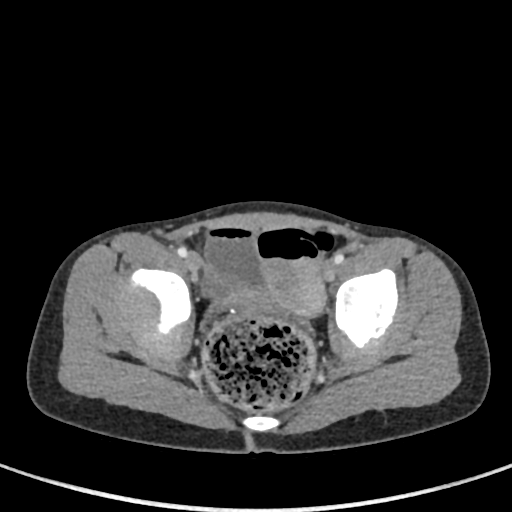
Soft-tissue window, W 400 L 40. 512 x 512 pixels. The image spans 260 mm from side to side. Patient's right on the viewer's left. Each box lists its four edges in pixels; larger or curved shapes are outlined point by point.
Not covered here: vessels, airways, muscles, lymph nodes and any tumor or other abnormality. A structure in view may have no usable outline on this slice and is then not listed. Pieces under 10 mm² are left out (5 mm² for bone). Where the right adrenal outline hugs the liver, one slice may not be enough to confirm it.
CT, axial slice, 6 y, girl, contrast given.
On this slice:
[{"structure": "rectum", "location": ["outline (236, 314) (285, 320) (312, 340) (315, 363) (311, 380) (305, 394) (291, 407) (273, 413) (247, 412) (225, 403) (209, 388) (201, 363) (204, 340) (219, 320)"]},
{"structure": "small intestine", "location": ["outline (220, 226) (240, 226) (251, 230) (298, 226) (331, 232) (335, 236) (335, 245) (320, 265) (326, 294) (321, 311) (313, 316) (300, 315) (272, 298) (249, 298) (228, 287) (211, 270) (204, 254) (207, 232)"]},
{"structure": "bones", "location": ["outline (140, 269) (172, 272) (179, 276) (187, 287) (189, 295) (189, 314) (185, 320) (174, 325) (167, 332) (162, 332) (159, 329) (162, 308) (158, 297) (152, 291) (143, 285) (135, 283) (133, 280) (134, 273)", "left=245, top=417, right=276, bottom=429", "outline (381, 270) (389, 270) (395, 277) (397, 293) (395, 310) (390, 323) (382, 334) (372, 337) (360, 347) (336, 322) (336, 295) (339, 288) (348, 280)"]},
{"structure": "skin surface", "location": ["outline (249, 201) (299, 204) (355, 221) (395, 228) (418, 236) (449, 255) (471, 285) (487, 340) (489, 384) (480, 405) (467, 417) (449, 425) (384, 443) (303, 455) (262, 453) (245, 456) (181, 451) (124, 441) (53, 419) (35, 405) (26, 380) (29, 349) (52, 278) (74, 249) (113, 228)"]}]